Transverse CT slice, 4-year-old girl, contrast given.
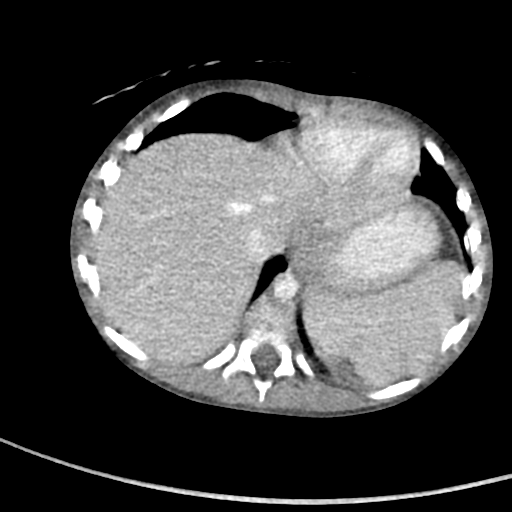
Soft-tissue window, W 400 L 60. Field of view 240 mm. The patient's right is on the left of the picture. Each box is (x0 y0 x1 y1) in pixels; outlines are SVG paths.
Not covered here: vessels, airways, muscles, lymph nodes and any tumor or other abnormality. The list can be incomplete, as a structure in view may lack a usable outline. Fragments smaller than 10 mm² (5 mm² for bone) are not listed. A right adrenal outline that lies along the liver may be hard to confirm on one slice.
Anatomy:
[{"structure": "liver", "location": ["outline M204 134L256 144L280 159L310 186L337 200L365 203L398 196L410 199L328 235L285 244L261 264L245 310L226 340L200 360L171 363L139 347L110 319L97 276V239L108 199L135 157L163 140Z"]},
{"structure": "right lung", "location": ["outline M221 95L249 98L262 106L281 111L287 120L253 139L230 131H180L150 141L147 139L161 124L171 118L204 100Z"]},
{"structure": "spinal canal", "location": ["(253 346 278 372)"]},
{"structure": "heart", "location": ["outline M334 121L384 124L410 135L418 147V162L405 189L380 199L336 197L300 175L272 144L277 136L294 128Z"]},
{"structure": "stomach", "location": ["outline M408 203L426 207L440 233L437 251L413 273L379 289L343 294L296 271L293 253L297 248L329 238Z"]},
{"structure": "spleen", "location": ["outline M441 259L452 260L461 266V299L436 352L419 371L390 383L371 385L358 375L347 358L325 351L313 339L304 314L310 290L316 288L341 296L370 294L399 284Z"]},
{"structure": "left kidney", "location": ["(322 355 341 367)"]},
{"structure": "left lung", "location": ["outline M424 153L428 154L434 163L442 170L451 186L455 206L461 214V224L459 228L455 225L448 212L439 202L414 190L413 185L415 180L422 176L421 166L422 155Z"]},
{"structure": "skeleton", "location": ["outline M80 254H83L85 256L88 264L93 265L96 268L97 282L99 287L97 297L94 296V293L89 286L88 282L84 280L80 274L77 261V258Z", "(82 198 102 233)", "(98 158 120 187)", "outline M106 326L110 327L117 333L123 335L131 341L146 355L147 358L145 360H139L124 351L105 333L104 328Z", "(119 130 142 150)", "(155 100 188 121)", "(203 343 235 369)", "outline M261 327L267 333L279 332L283 335L282 340L290 350L291 364L294 370L293 373L291 375L278 376L274 374L275 370L281 363V353L268 338L261 341L256 347L252 349L250 353V359L255 370L254 373L246 370H236L225 379L222 374L237 357L242 342L252 335L253 329L259 330Z", "(254 380 271 401)", "(296 354 312 375)", "outline M416 378H418L419 381L414 387L395 396L381 399H376L370 396V394L382 390L390 385Z", "(425 141 444 164)", "(441 317 470 351)", "(457 188 470 212)", "(462 262 482 298)", "(464 227 481 253)"]},
{"structure": "outer skin contour", "location": ["outline M233 77L268 80L313 92L359 96L401 106L433 126L463 164L489 227L493 251L491 292L481 324L466 349L443 375L418 394L384 409L337 417H299L209 405L172 393L131 370L107 348L92 327L74 285L69 253L72 214L88 172L111 139L136 114L163 94L196 80Z"]}]